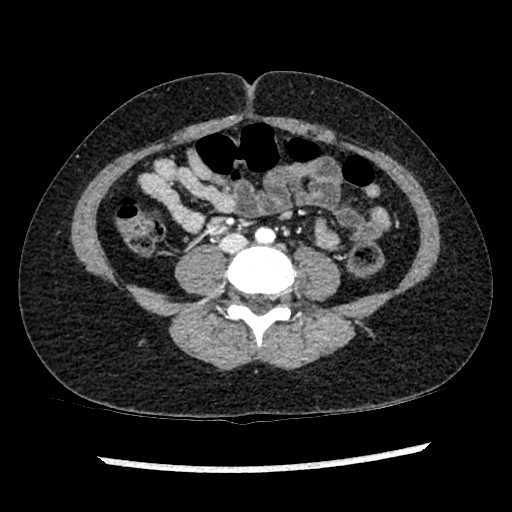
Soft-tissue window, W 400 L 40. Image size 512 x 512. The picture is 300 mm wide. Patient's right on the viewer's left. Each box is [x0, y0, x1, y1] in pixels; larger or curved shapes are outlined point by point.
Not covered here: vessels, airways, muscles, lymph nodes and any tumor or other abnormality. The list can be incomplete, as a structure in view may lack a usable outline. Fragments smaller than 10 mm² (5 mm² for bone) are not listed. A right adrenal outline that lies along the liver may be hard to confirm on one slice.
Transverse CT slice, 9 y, girl, contrast-enhanced.
Anatomy:
- Small intestine: outline 285,136 309,140 338,164 350,154 365,157 375,170 379,194 371,198 356,187 342,183 339,202 351,206 367,220 370,209 380,206 390,217 390,227 379,237 354,241 348,239 355,230 353,227 343,226 331,212 314,205 293,206 259,217 221,213 211,203 173,180 169,184 181,202 205,217 201,229 192,234 179,225 167,207 146,194 136,182 136,177 151,170 152,163 158,158 168,158 176,166 186,167 186,151 191,148 199,162 215,175 226,178 236,170 262,190 260,178 263,175 279,165 290,163 282,144; outline 315,216 322,216 325,219 327,227 335,231 339,235 339,242 345,245 346,248 344,250 329,251 321,249 315,244
- Large intestine: outline 125,196 131,196 143,209 157,210 165,223 165,237 163,241 157,242 153,252 148,255 140,255 131,250 116,227 115,215 117,204 118,201; outline 258,121 266,122 273,127 281,150 279,161 270,170 255,173 240,164 236,165 228,175 223,176 206,167 197,155 194,143 203,134 217,131 236,137 242,126; outline 363,239 371,240 377,244 383,253 384,261 377,271 369,275 357,277 352,275 348,271 347,259 350,250 354,244 359,240
- Skeleton: outline 266,247 278,250 289,260 295,272 293,282 286,290 277,293 247,293 238,289 228,279 226,274 233,259 242,250; outline 231,305 244,306 257,316 262,316 270,310 277,307 286,307 290,311 290,315 286,320 274,320 264,330 262,334 261,344 258,345 253,330 242,318 233,319 227,316 227,309
- Outer skin contour: outline 281,70 331,78 373,97 421,139 456,183 483,236 493,286 487,323 473,353 449,380 421,397 350,413 258,415 209,421 166,419 120,413 77,396 49,371 34,350 22,321 18,297 20,257 26,233 53,178 80,143 109,114 154,86 195,74 224,72 254,78